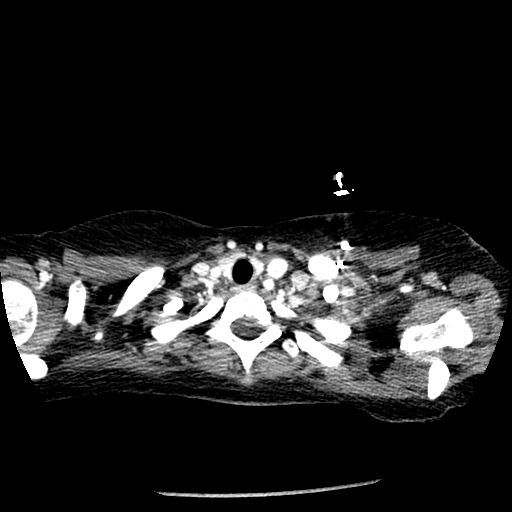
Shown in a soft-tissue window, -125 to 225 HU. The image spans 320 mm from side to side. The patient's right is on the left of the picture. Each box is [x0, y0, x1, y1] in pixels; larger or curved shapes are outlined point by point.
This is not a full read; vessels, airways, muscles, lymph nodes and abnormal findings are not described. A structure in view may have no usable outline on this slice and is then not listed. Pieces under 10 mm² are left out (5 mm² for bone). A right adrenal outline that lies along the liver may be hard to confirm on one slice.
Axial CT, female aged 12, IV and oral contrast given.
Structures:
- Spinal canal: [230, 316, 263, 341]
- Esophagus: [232, 286, 250, 293]
- Bones: [3, 281, 37, 345]; [21, 354, 47, 377]; [65, 280, 85, 324]; outline 153,267 160,267 163,270 158,286 153,288 132,307 123,313 116,315 115,313 118,306 130,284 142,272; outline 212,297 219,297 223,301 222,305 211,317 184,328 171,340 165,343 160,343 152,334 152,330 156,326 164,323 166,320 186,320 193,317 208,303; outline 172,296 181,299 181,307 172,315 160,315 163,312 163,307 172,299; outline 249,290 263,300 266,310 270,315 270,322 279,327 281,334 257,353 247,371 235,350 225,342 213,339 207,332 220,319 228,300 237,294 with a hole 244,314 247,316 252,315 259,320 259,323 268,326 259,337 251,341 241,340 229,328 232,321; outline 276,299 282,300 282,303 286,307 289,307 295,315 278,315 271,304 272,301; outline 297,331 306,333 317,342 338,354 341,358 339,363 336,366 324,365 299,346 296,355 292,356 284,348 283,344 289,340 296,345 297,340 295,333; [308, 255, 345, 280]; [315, 319, 350, 344]; [323, 284, 339, 302]; outline 451,309 458,310 471,329 472,338 463,347 445,345 437,350 420,350 419,352 412,352 411,354 400,348 403,334 408,328 433,323; [428, 358, 449, 398]
- Skin surface: outline 131,209 162,210 214,226 252,226 301,216 358,210 386,210 436,218 463,230 510,272 510,297 493,350 473,389 460,405 433,421 392,423 331,403 252,406 175,395 129,393 50,399 42,394 26,369 7,323 8,315 1,300 1,237 61,230